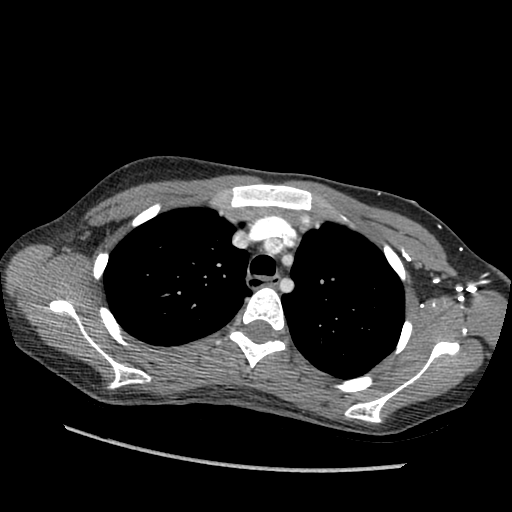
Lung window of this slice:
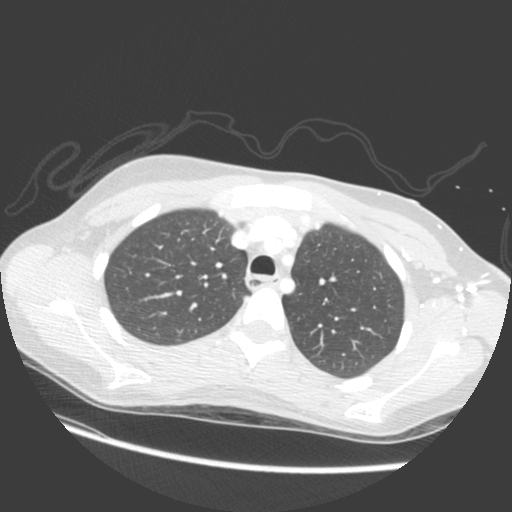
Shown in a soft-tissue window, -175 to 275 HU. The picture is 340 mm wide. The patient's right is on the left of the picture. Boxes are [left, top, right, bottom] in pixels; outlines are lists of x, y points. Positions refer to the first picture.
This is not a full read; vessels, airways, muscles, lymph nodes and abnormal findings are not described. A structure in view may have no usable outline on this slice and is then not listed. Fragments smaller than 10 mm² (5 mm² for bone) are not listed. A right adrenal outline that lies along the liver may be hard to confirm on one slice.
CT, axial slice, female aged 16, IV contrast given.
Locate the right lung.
Outline 190,207 212,209 235,227 231,243 248,253 245,283 250,294 243,299 233,317 212,333 179,345 147,343 128,333 112,313 104,291 104,271 112,250 133,229 161,213.
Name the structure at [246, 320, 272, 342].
Spinal canal.
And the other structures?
- Left lung: outline 328,223 358,234 371,243 396,274 403,290 403,322 395,346 366,371 353,377 333,375 309,360 296,346 282,306 282,297 296,287 290,271 302,239 310,231 319,230
- Esophagus: [247, 275, 280, 288]
- Skeleton: outline 54,300 64,300 68,301 71,304 86,334 105,354 119,364 142,371 149,376 149,380 147,381 145,377 142,377 141,378 143,381 141,382 131,382 130,385 122,384 116,387 110,387 116,377 113,366 86,339 77,321 72,316 67,312 54,312 49,308 50,303; [93, 253, 107, 278]; outline 101,308 105,308 112,315 119,328 119,334 126,343 125,345 116,340 108,331 100,315; outline 156,204 159,206 159,209 154,216 137,225 132,224 134,219 139,214; outline 234,331 241,332 256,344 277,340 282,342 285,347 282,350 266,354 257,361 253,367 251,367 242,349 236,342 230,338 230,334; [231, 184, 311, 210]; [243, 288, 283, 330]; [338, 376, 371, 392]; outline 441,341 456,342 459,345 459,349 454,354 445,353 440,354 434,358 419,377 387,399 380,408 380,420 378,422 361,418 349,417 345,414 350,407 356,404 378,399 392,392 410,380 427,363 434,346; outline 386,248 388,248 399,260 403,268 403,277 398,273 388,260 385,252; outline 407,321 411,324 412,327 410,336 404,348 396,353 402,328 405,322
- Outer skin contour: outline 153,156 181,156 269,172 317,176 394,194 430,212 510,281 510,296 497,339 467,398 455,409 407,431 375,437 336,431 233,405 192,402 186,405 109,405 85,395 30,357 14,338 1,296 1,254 25,233 64,213 113,171 135,160